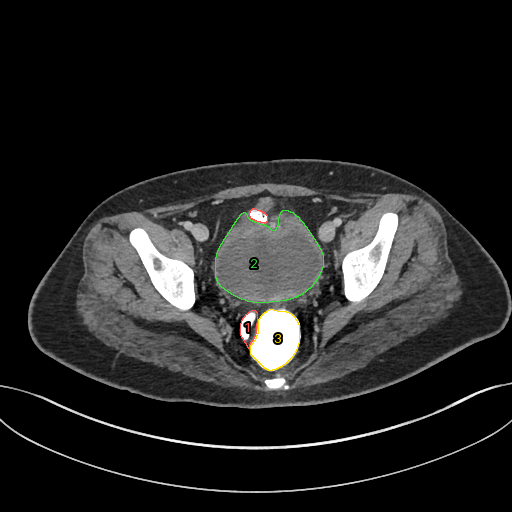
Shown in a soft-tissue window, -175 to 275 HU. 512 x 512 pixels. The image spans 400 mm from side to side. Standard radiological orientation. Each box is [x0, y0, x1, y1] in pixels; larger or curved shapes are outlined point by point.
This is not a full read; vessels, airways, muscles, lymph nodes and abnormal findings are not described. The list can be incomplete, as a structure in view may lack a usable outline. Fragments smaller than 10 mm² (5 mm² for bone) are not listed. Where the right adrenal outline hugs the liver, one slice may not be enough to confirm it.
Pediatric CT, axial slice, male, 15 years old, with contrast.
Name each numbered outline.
1: large intestine
2: urinary bladder
3: rectum
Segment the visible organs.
Urinary bladder: outline 282,210 298,216 321,249 323,267 318,278 305,292 286,300 253,302 231,294 219,285 215,277 215,257 223,239 243,212 251,220 274,230; about 46.5 cm² on this slice
Large intestine: outline 251,310 255,310 257,312 257,323 255,336 248,348 240,335 240,323 245,314; outline 252,208 264,212 267,215 267,221 264,223 250,218 249,212; about 4.3 cm² on this slice
Rectum: outline 269,309 289,312 299,324 299,343 295,353 285,364 272,370 264,368 250,354 250,345 258,332 258,319; about 14.1 cm² on this slice
Skeleton: outline 136,228 141,228 147,234 154,247 162,255 170,259 182,261 192,270 195,299 189,308 183,310 176,307 155,288 137,250 130,242 130,234; [265, 378, 285, 388]; outline 389,212 397,216 397,227 384,271 376,286 364,298 354,302 348,299 344,292 342,262 350,252 365,247 373,240 382,216
Outer skin contour: outline 289,158 333,160 379,168 428,193 477,240 500,269 510,285 510,320 496,334 388,387 340,401 295,407 239,409 183,400 150,399 80,375 46,355 36,345 28,327 32,296 76,230 104,200 133,184 170,172 212,164